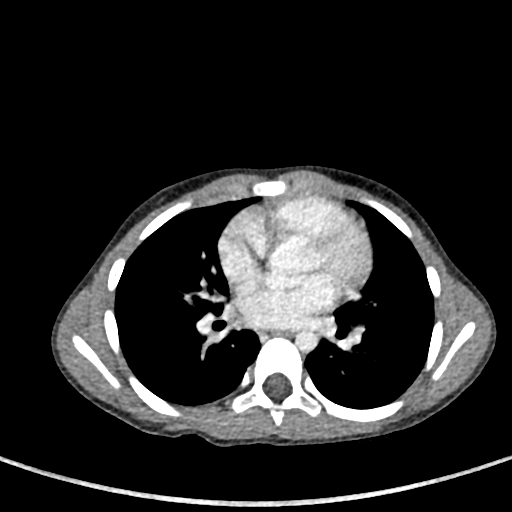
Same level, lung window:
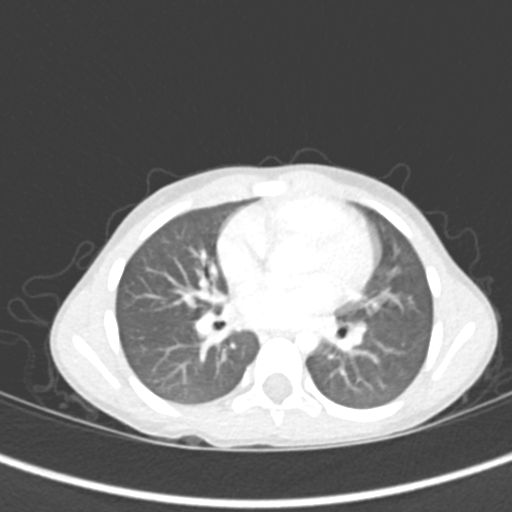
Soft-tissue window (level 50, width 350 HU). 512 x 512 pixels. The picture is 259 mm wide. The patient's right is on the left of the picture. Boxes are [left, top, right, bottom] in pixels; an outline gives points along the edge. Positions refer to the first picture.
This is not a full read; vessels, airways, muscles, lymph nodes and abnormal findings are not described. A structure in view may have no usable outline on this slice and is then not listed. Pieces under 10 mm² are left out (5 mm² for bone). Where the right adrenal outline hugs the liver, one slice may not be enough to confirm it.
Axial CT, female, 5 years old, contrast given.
On this slice:
| Organ or tissue | Where |
|---|---|
| Right lung | outline 241,200 247,203 226,219 215,244 217,263 227,292 219,291 201,272 198,273 198,289 177,291 193,308 196,306 195,296 221,306 218,314 209,309 195,321 195,330 202,339 199,344 201,362 211,346 218,346 233,332 252,332 257,337 259,348 239,382 228,393 203,403 179,403 165,399 138,378 120,343 116,290 124,267 144,241 173,218 190,210 with a hole 212,263 218,270 214,279 209,272 |
| Right nipple region | [154, 195, 167, 207] |
| Heart | outline 298,195 333,198 360,217 371,245 371,269 356,293 336,307 317,327 300,330 252,325 244,321 234,307 218,252 219,238 230,221 245,208 264,200 |
| Spinal canal | [264, 373, 290, 400] |
| Esophagus | [264, 329, 296, 341] |
| Left lung | outline 359,205 380,214 409,241 423,265 433,300 431,334 419,372 394,399 374,407 349,407 328,398 316,386 306,366 306,359 323,342 350,356 367,353 355,349 366,331 362,321 348,322 345,335 337,335 341,325 337,319 338,312 355,304 374,309 379,304 376,297 369,299 364,294 378,261 380,245 366,218 356,207 |
| Bones | outline 77,336 82,339 94,352 106,369 117,381 117,386 112,385 104,375 76,348 74,344 74,338; [104, 312, 117, 349]; [108, 260, 123, 288]; outline 132,379 135,379 150,392 165,402 176,413 174,415 169,415 153,409 134,390 131,384; outline 182,203 186,203 187,206 173,215 145,237 141,236 144,229 155,218 169,208; outline 275,338 288,341 298,353 301,361 302,387 308,379 323,397 345,408 368,410 396,402 400,404 399,407 390,415 372,421 338,417 331,414 321,403 315,415 296,407 283,408 282,404 292,393 293,387 286,375 274,372 265,378 261,387 272,407 254,405 236,411 233,407 234,401 254,385 254,370 263,346; [242, 375, 248, 384]; [254, 182, 285, 195]; [272, 410, 282, 423]; outline 371,202 376,202 384,206 398,216 409,229 409,234 406,234 399,229 375,208 371,204; [427, 268, 439, 294]; [428, 324, 441, 365]; outline 469,323 473,325 472,333 454,352 442,373 437,378 435,378 434,373 444,360 455,339 462,329 |
| Skin surface | outline 297,165 336,168 375,180 399,194 422,216 450,258 483,295 493,314 495,342 487,363 474,381 445,407 407,429 369,441 307,448 268,445 220,447 192,437 152,435 104,411 78,392 56,363 52,350 54,323 71,292 125,219 155,193 199,174 227,168 |